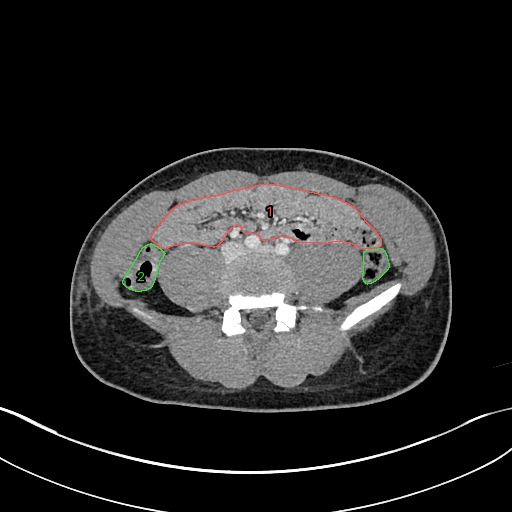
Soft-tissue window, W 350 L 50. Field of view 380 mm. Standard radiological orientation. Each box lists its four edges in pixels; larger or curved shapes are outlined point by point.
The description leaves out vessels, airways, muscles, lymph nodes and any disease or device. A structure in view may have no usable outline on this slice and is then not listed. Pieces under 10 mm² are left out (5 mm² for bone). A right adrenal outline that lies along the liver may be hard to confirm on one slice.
Axial CT, 15 y, male, contrast given.
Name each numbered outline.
1: small intestine
2: large intestine
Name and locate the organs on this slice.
Large intestine: outline (150, 243) (154, 244) (165, 253) (159, 262) (154, 282) (152, 286) (146, 290) (135, 291) (129, 289) (122, 283) (122, 280) (141, 248); left=362, top=248, right=389, bottom=284; 11.2 cm²
Small intestine: outline (265, 183) (332, 196) (346, 202) (376, 231) (381, 245) (359, 248) (341, 241) (297, 242) (286, 236) (262, 240) (255, 233) (244, 233) (237, 225) (214, 247) (183, 243) (162, 248) (150, 239) (165, 216) (179, 204); 54.5 cm²
Bones: left=133, top=308, right=147, bottom=317; outline (273, 293) (283, 294) (283, 302) (285, 304) (294, 307) (305, 307) (304, 309) (299, 309) (297, 311) (295, 315) (295, 322) (287, 331) (276, 331) (274, 329) (278, 321) (275, 318) (275, 313) (278, 308) (277, 306) (241, 308) (238, 310) (240, 314) (239, 323) (244, 331) (233, 335) (228, 335) (223, 331) (222, 324) (224, 312) (231, 307) (229, 302) (230, 296) (241, 295) (259, 297) (262, 295) (271, 295); left=314, top=306, right=323, bottom=312; outline (396, 284) (399, 284) (399, 289) (390, 300) (348, 328) (342, 328) (342, 324) (346, 318) (355, 309)
Skin surface: outline (218, 148) (308, 148) (332, 152) (387, 172) (423, 198) (436, 215) (447, 244) (451, 315) (441, 355) (421, 382) (399, 395) (366, 405) (306, 411) (238, 411) (147, 401) (107, 385) (82, 364) (70, 331) (70, 288) (76, 260) (88, 233) (118, 199) (152, 173) (192, 154)